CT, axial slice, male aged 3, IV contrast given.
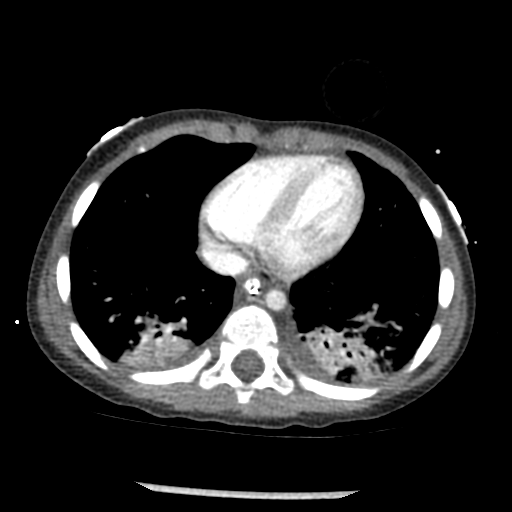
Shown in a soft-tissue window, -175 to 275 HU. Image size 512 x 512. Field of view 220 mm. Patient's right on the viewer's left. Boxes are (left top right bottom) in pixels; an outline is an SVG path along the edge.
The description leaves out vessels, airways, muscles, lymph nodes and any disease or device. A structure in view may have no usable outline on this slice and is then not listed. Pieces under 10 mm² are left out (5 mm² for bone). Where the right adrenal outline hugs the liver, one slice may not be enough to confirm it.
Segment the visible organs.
| Organ or tissue | Where |
|---|---|
| Right lung | outline M176 136H196L215 144H250L253 147L246 160L215 182L203 196L195 224L197 242L193 253L203 267L233 280L231 306L211 334L199 343L190 336L188 318L181 313L177 319L167 321L148 309L137 313L131 322L133 328L108 356L88 336L74 310L70 274L72 240L106 180L129 160Z |
| Heart | outline M290 153L340 156L354 166L361 181L363 200L352 232L331 256L292 277L222 263L207 251L202 242L200 211L204 200L218 183L238 168L263 156Z |
| Spinal canal | (233 352 261 379) |
| Esophagus | (240 272 267 299) |
| Left lung | outline M354 153L386 170L404 186L431 233L437 252V299L422 335H411L395 319L384 318L379 312L378 301L359 307L338 328L322 321L305 331L298 327L296 308L290 299L292 287L331 268L354 234L364 212L366 192L353 159Z |
| Bones | (56 256 69 301); outline M72 323L76 324L84 333L96 349L106 368H103L93 362L80 348L71 332L70 328Z; (72 183 97 225); outline M206 349L210 353L209 358L190 381H179L169 384H145L135 380L132 377L133 374L139 372L164 371L185 366L196 360Z; outline M247 306L260 308L270 317L277 337L273 345L278 350L276 362L293 386L286 394L269 386L261 389L256 387L252 389L248 401L241 403L238 401L237 389L229 384L218 383L206 389L199 382L202 373L214 366L220 358V346L226 340L222 331L227 320L234 312Z with a hole M246 348L256 350L265 364L263 373L249 385L242 383L230 369L235 355Z; outline M301 374L308 378L331 385L352 388L376 389V391L368 397L357 400H342L328 398L306 389L299 380V376Z; (409 324 440 370); (420 198 441 237); (439 268 454 307) |
| Skin surface | outline M185 109L220 110L272 120H348L397 147L443 191L457 211L465 231L473 271L475 309L463 352L437 384L407 405L373 419L317 429H258L162 418L118 405L84 388L50 361L30 329L27 288L34 254L54 206L86 155L108 132L136 118Z |